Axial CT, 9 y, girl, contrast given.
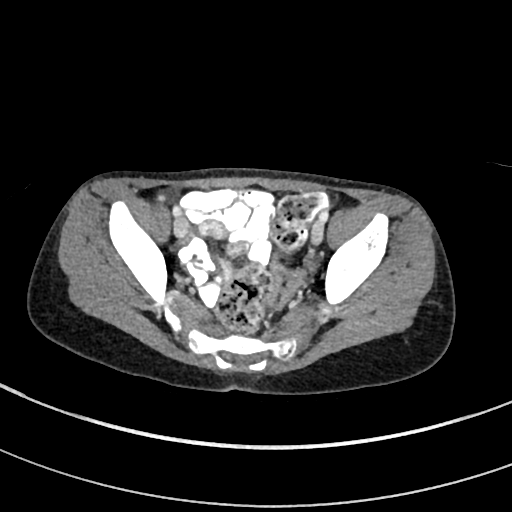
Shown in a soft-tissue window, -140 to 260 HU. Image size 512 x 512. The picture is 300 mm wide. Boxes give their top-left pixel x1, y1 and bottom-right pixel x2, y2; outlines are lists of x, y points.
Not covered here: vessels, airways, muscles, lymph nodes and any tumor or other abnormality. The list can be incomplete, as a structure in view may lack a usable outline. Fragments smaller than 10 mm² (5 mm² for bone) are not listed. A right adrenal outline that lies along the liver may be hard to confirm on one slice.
Anatomy:
The small intestine is at outline [232, 188, 260, 190, 274, 197, 274, 213, 268, 231, 270, 256, 267, 265, 253, 260, 243, 262, 221, 286, 215, 303, 209, 309, 173, 249, 174, 243, 193, 228, 180, 200, 191, 191]. Large intestine: x1=154 y1=187 x2=170 y2=203; x1=269 y1=191 x2=329 y2=254. Rectum: outline [249, 262, 264, 266, 273, 275, 274, 280, 265, 297, 265, 316, 262, 323, 251, 333, 239, 333, 219, 324, 212, 310, 225, 283, 241, 266]. Gonad (ovary): x1=306 y1=256 x2=320 y2=273. Skeleton: outline [117, 201, 125, 204, 134, 221, 153, 241, 163, 256, 166, 268, 164, 296, 166, 301, 162, 304, 156, 305, 157, 302, 138, 281, 112, 242, 109, 231, 110, 212, 112, 205]; x1=164 y1=305 x2=180 y2=330; outline [192, 330, 196, 330, 208, 337, 218, 340, 225, 339, 232, 335, 258, 339, 264, 343, 283, 341, 291, 342, 294, 340, 296, 352, 293, 356, 287, 357, 282, 353, 279, 356, 276, 356, 272, 349, 266, 349, 249, 354, 234, 353, 224, 349, 219, 349, 215, 352, 215, 355, 231, 365, 226, 368, 221, 368, 216, 363, 216, 357, 213, 353, 197, 353, 190, 347, 188, 338, 189, 333]; x1=249 y1=360 x2=266 y2=370; outline [377, 213, 382, 213, 387, 217, 387, 240, 379, 263, 347, 297, 331, 304, 326, 297, 325, 290, 325, 278, 330, 259, 344, 243, 358, 234]. Outer skin contour: outline [215, 167, 319, 174, 383, 184, 413, 197, 427, 212, 439, 234, 453, 281, 455, 320, 451, 339, 442, 356, 423, 373, 389, 385, 320, 395, 262, 396, 181, 389, 126, 375, 83, 359, 38, 331, 27, 310, 30, 275, 54, 220, 83, 183, 98, 174, 118, 170, 176, 172].